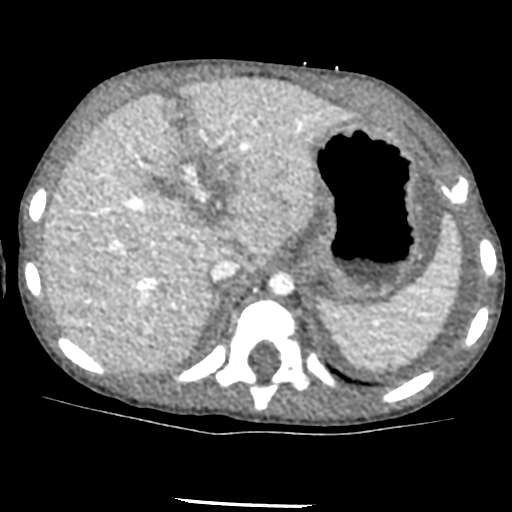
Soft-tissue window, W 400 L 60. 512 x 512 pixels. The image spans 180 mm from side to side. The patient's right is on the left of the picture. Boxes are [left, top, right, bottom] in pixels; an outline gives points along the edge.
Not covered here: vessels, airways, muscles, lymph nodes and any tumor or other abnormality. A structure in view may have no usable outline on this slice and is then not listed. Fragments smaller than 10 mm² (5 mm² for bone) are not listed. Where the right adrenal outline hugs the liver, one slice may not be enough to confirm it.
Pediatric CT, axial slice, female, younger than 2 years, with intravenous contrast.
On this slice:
Liver at outline 240,76 293,83 336,106 357,112 361,118 331,127 317,138 311,154 316,210 300,233 287,239 257,268 245,270 229,258 221,259 210,267 211,301 207,320 193,347 182,359 169,367 150,372 112,365 80,346 65,332 48,297 44,277 44,231 60,177 89,133 123,104 147,94 172,93 182,86. Right adrenal gland: [211, 290, 219, 321]. Spinal canal at [253, 348, 275, 372]. Stomach at outline 354,123 370,124 385,130 410,152 416,164 412,201 417,252 412,271 393,291 369,298 345,297 323,281 301,283 295,277 300,258 320,220 320,198 313,170 316,145 326,132. Spleen: outline 446,210 459,231 461,272 453,305 440,331 422,353 396,369 376,372 353,365 324,327 316,310 316,298 321,295 347,304 366,305 395,296 432,261 440,222. The bones are at [25, 263, 40, 295]; [29, 189, 46, 221]; [58, 338, 103, 373]; [177, 345, 225, 381]; outline 261,300 271,300 291,315 294,328 287,337 297,343 301,370 308,384 300,390 291,381 281,381 266,406 257,409 250,388 272,385 272,378 281,365 280,352 273,342 262,339 249,351 247,364 255,375 253,383 238,380 223,386 215,376 229,362 230,344 236,332 237,320 245,308; [307, 353, 334, 385]; [384, 371, 433, 402]; [442, 177, 467, 203]; [465, 308, 488, 345]; [479, 239, 496, 275]. Skin surface at outline 190,58 248,59 365,74 406,94 452,141 475,178 507,262 510,285 486,349 472,369 446,393 413,413 382,422 342,427 260,425 160,413 120,403 80,384 47,353 28,321 13,275 18,215 26,186 58,129 94,87 138,66.